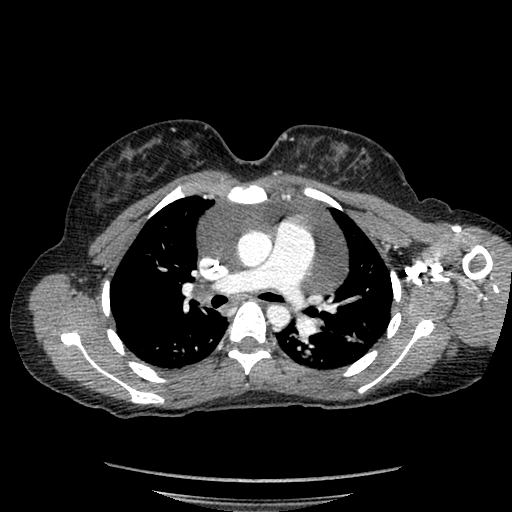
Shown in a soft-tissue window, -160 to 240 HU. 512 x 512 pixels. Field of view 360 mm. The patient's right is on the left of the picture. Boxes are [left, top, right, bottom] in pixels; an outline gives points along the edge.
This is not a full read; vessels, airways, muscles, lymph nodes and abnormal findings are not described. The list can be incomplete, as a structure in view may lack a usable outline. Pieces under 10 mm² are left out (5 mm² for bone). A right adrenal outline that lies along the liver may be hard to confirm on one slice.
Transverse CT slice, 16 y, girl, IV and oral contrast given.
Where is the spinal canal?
Outline 246,337 254,338 257,341 258,347 255,351 244,352 239,348 240,341.
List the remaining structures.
Right breast: outline 178,119 199,120 213,127 226,144 231,161 216,169 193,171 168,181 129,205 91,242 79,246 69,243 65,238 68,205 90,164 122,136 150,124
Right lung: outline 192,196 208,200 210,204 199,213 193,227 195,266 189,272 190,279 178,282 183,297 181,310 187,314 193,302 206,316 208,309 215,311 226,325 215,346 197,360 187,357 182,346 171,350 178,357 175,355 168,363 147,361 126,344 118,331 110,303 110,286 126,253 147,222 169,204 with a hole 156,259 168,269 167,272 162,274 155,267
Esophagus: [223, 299, 241, 311]
Left breast: outline 296,125 347,130 384,148 399,164 415,195 415,205 403,209 368,193 271,169 266,162 268,152 284,131
Left lung: outline 332,209 347,214 379,252 389,270 392,302 384,334 362,356 347,365 323,370 291,359 279,346 276,334 292,322 297,337 307,342 322,323 308,310 315,308 331,313 336,310 338,305 334,301 334,293 348,271 348,252 342,232 332,217
Skeleton: outline 72,331 75,331 78,334 80,337 81,344 87,355 101,369 138,391 154,393 162,398 163,401 150,403 137,403 132,401 130,393 122,385 103,374 94,367 86,359 82,351 76,345 72,344 67,346 61,340 61,335 63,333 68,333; outline 107,281 109,283 108,315 106,315 103,312 101,305 102,290 104,284; outline 109,329 111,329 119,338 124,352 122,354 116,351 109,340 107,335 107,331; outline 131,362 136,362 147,366 159,378 164,380 162,382 151,382 139,376 130,367 129,364; outline 178,186 181,188 183,196 178,197 167,203 152,215 150,215 152,210; outline 251,185 256,185 263,189 266,195 266,198 263,201 256,203 240,203 233,201 228,197 228,194 233,188 240,187 242,189 245,189; outline 233,349 236,349 241,353 248,354 255,353 259,350 264,350 268,351 270,355 267,358 262,358 258,360 251,367 247,374 244,371 242,365 236,359 231,358 228,355 228,353; outline 248,301 255,302 265,322 265,339 261,343 250,335 246,335 239,341 232,341 230,339 230,328 234,322 236,313 240,307 245,302; outline 306,188 315,189 324,193 337,202 341,208 339,209 320,199 316,199 306,195 304,193 304,190; outline 372,351 376,352 376,356 369,365 356,374 350,376 344,375 355,362; outline 422,319 428,319 434,325 433,329 428,334 428,336 419,337 411,345 401,360 389,372 372,386 362,392 359,392 358,390 362,386 372,382 379,377 400,356 411,339 416,326; outline 397,313 400,315 400,324 396,332 391,337 388,337 387,329 390,321; [390, 272, 401, 301]; outline 476,245 481,245 487,250 492,258 492,268 488,273 477,279 474,279 471,276 466,275 464,272 462,267 462,260
Outer skin contour: outline 175,119 192,119 208,124 235,154 252,160 263,155 283,132 293,126 315,124 356,132 379,144 396,160 418,195 479,214 508,231 511,240 510,296 497,339 479,377 470,385 443,395 409,393 346,409 292,404 196,411 177,417 118,417 78,403 38,381 24,363 10,323 12,301 22,278 36,259 60,238 72,192 93,159 114,141 138,128